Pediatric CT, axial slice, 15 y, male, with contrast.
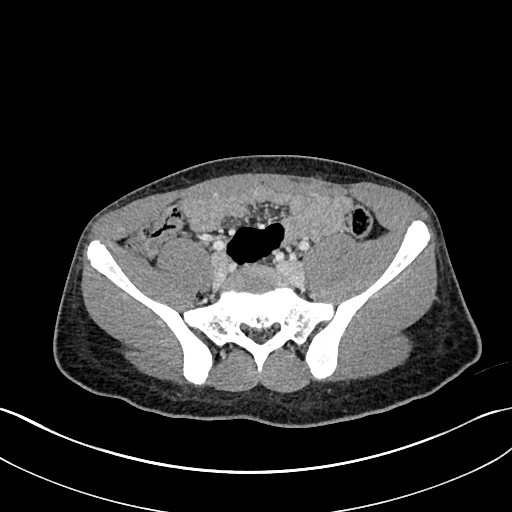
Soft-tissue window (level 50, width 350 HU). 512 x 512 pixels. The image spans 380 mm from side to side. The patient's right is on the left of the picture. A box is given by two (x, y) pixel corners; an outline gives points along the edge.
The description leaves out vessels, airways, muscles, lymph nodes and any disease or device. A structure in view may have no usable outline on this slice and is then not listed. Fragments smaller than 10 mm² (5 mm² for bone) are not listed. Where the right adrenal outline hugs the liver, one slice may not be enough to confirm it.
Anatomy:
Small bowel: outline (262, 183) (285, 194) (349, 196) (352, 203) (346, 215) (345, 229) (314, 240) (299, 239) (284, 246) (287, 228) (282, 220) (290, 213) (290, 208) (286, 205) (270, 201) (250, 204) (250, 213) (246, 216) (239, 219) (225, 217) (215, 231) (200, 233) (188, 228) (177, 203) (184, 198) (212, 199) (231, 196)
Large bowel: outline (172, 204) (176, 204) (183, 215) (183, 227) (177, 235) (170, 237) (162, 244) (153, 259) (143, 257) (124, 246) (124, 242) (129, 237); (224, 220)-(285, 266); (348, 203)-(373, 239)
Bone: outline (418, 220) (428, 230) (427, 243) (401, 271) (356, 310) (339, 340) (336, 366) (323, 378) (317, 378) (311, 372) (306, 354) (314, 337) (328, 325) (332, 316) (317, 322) (301, 343) (288, 339) (273, 349) (260, 370) (253, 354) (245, 347) (233, 341) (220, 345) (185, 320) (187, 328) (211, 355) (205, 380) (199, 384) (190, 381) (184, 375) (181, 344) (169, 326) (151, 308) (96, 269) (87, 256) (88, 246) (97, 240) (140, 292) (175, 310) (182, 319) (185, 312) (216, 303) (224, 292) (260, 295) (284, 287) (307, 302) (330, 304) (334, 314) (342, 302) (361, 294) (381, 277) (398, 252) (408, 228) with a hole (275, 321) (280, 324) (280, 330) (261, 343) (254, 342) (239, 329) (242, 322) (259, 329)
Body surface (skin): outline (263, 154) (311, 156) (344, 162) (396, 180) (418, 193) (437, 217) (457, 283) (479, 333) (481, 350) (477, 360) (425, 397) (358, 419) (314, 427) (277, 427) (250, 419) (168, 417) (114, 397) (93, 393) (69, 379) (54, 358) (54, 329) (78, 241) (94, 216) (126, 194) (180, 170) (221, 158)